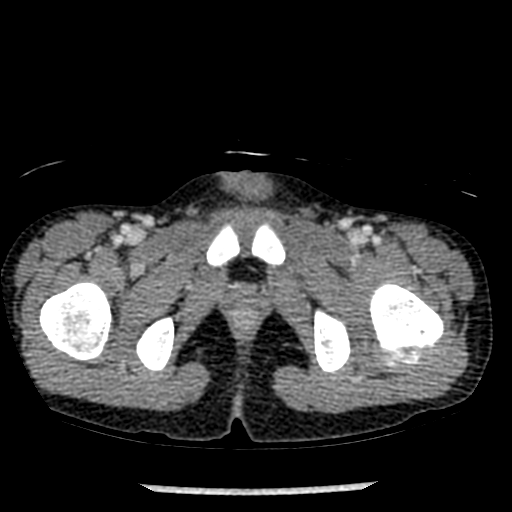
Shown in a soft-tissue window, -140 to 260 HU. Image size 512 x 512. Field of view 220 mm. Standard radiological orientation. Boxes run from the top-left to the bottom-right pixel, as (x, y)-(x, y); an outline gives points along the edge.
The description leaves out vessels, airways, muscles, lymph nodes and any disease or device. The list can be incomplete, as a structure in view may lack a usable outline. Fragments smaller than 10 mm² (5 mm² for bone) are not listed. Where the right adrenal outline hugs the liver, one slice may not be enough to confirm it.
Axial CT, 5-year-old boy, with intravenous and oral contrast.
Outlined structures:
[{"structure": "rectum", "location": ["outline (239, 309) (258, 310) (263, 314) (263, 317) (259, 325) (249, 339) (242, 339) (236, 336) (233, 333) (228, 322) (228, 313) (233, 310)"]},
{"structure": "prostate", "location": ["outline (239, 284) (255, 284) (261, 288) (267, 295) (268, 308) (265, 310) (256, 309) (248, 306) (228, 307) (225, 302) (226, 291) (229, 288)"]},
{"structure": "right proximal femur", "location": ["outline (80, 282) (96, 283) (107, 295) (111, 313) (110, 329) (102, 351) (98, 357) (88, 361) (75, 359) (60, 351) (46, 336) (39, 322) (40, 310) (47, 298) (64, 292)"]},
{"structure": "left proximal femur", "location": ["outline (385, 284) (398, 284) (414, 293) (439, 316) (444, 326) (443, 334) (436, 344) (425, 347) (416, 361) (400, 367) (390, 367) (385, 363) (370, 318) (372, 297) (376, 290)"]},
{"structure": "other bones", "location": ["outline (165, 318) (170, 318) (173, 324) (172, 349) (165, 365) (160, 370) (151, 370) (144, 365) (138, 356) (136, 351) (137, 343) (150, 326)", "outline (226, 226) (229, 226) (237, 237) (239, 251) (220, 265) (213, 265) (208, 262) (206, 255) (214, 239)", "outline (263, 225) (267, 225) (275, 234) (283, 248) (285, 257) (283, 261) (279, 264) (269, 263) (252, 253) (252, 244) (256, 232)", "outline (317, 311) (341, 322) (345, 328) (349, 342) (350, 352) (348, 358) (341, 367) (332, 372) (324, 371) (316, 359) (314, 347) (314, 316)"]},
{"structure": "outer skin contour", "location": ["outline (228, 169) (288, 174) (345, 202) (433, 220) (463, 236) (483, 265) (492, 314) (490, 353) (471, 391) (454, 405) (380, 431) (297, 443) (264, 443) (241, 433) (208, 441) (183, 441) (121, 432) (74, 419) (51, 406) (22, 359) (1, 303) (1, 256) (26, 227) (55, 210) (84, 204) (148, 204) (198, 176)"]}]